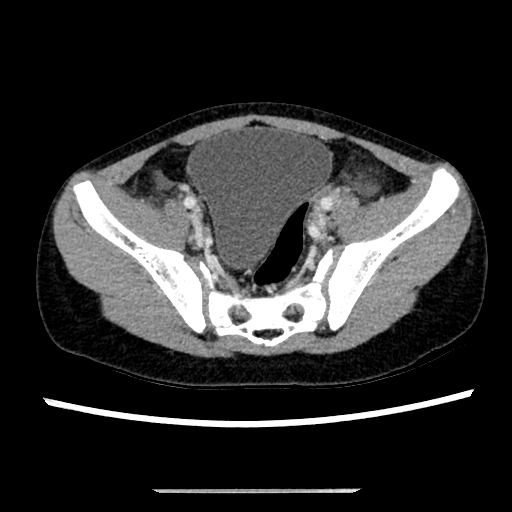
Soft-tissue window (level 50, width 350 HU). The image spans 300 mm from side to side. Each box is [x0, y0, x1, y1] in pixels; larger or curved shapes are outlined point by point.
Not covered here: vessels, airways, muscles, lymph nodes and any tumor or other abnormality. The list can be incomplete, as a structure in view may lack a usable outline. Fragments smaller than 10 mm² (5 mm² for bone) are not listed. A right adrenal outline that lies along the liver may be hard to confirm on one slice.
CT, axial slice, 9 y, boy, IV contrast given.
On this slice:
Large bowel at outline 153,169 161,171 170,180 174,182 175,185 166,191 158,190 151,176 151,171; outline 307,198 311,200 311,204 305,219 305,250 301,261 281,285 271,288 255,287 250,282 252,273 270,250 285,219 294,208. The bladder is at outline 254,126 288,130 319,141 331,154 331,169 324,184 304,197 285,216 262,258 251,267 234,269 218,253 210,210 187,175 185,165 192,149 202,140 229,130. Bone: outline 86,181 91,183 102,203 125,228 153,246 176,251 183,256 201,286 201,312 205,326 200,332 185,321 149,272 131,254 88,223 74,190 75,185; [200, 262, 212, 286]; outline 329,250 332,252 332,262 319,283 325,301 325,310 312,330 293,333 275,345 257,344 239,334 220,335 217,332 217,327 209,317 208,298 211,292 233,298 236,296 241,301 285,295 315,282 313,278 318,265 with a hole 293,302 304,307 303,318 296,324 281,316 286,306 with a hole 234,303 242,303 252,316 250,320 239,326 233,325 227,315 227,309 with a hole 264,327 281,327 284,332 271,341 251,334 254,329; outline 442,168 457,184 458,191 454,200 437,219 398,244 384,258 345,321 332,329 327,318 330,308 328,282 345,247 351,243 377,239 400,224 426,195 434,172. Body surface (skin) at outline 235,102 285,102 325,110 427,150 460,173 481,215 487,244 487,275 479,312 459,338 403,369 367,383 333,388 273,389 190,389 153,383 71,355 52,341 37,303 36,257 46,215 60,187 89,161 158,126 196,110.